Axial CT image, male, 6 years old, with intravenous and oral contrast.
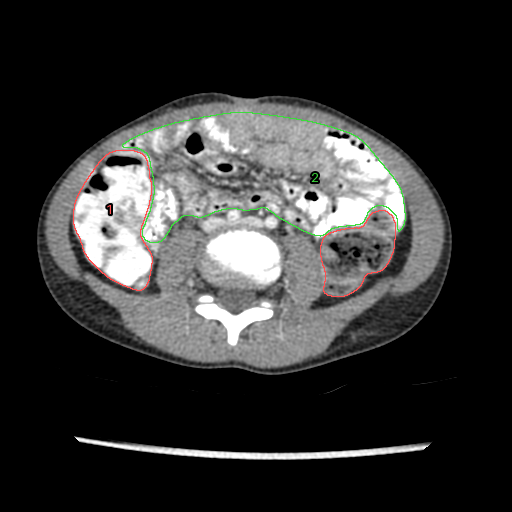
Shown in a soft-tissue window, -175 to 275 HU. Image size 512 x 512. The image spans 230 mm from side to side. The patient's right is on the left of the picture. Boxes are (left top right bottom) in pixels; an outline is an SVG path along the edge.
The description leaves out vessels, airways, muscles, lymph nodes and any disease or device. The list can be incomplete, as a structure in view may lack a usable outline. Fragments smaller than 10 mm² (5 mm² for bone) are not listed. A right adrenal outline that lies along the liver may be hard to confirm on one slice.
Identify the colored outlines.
1: large intestine
2: small intestine
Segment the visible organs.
- Small intestine: outline M230 112L307 120L357 136L401 189L405 212L402 228L398 231L396 216L382 205L373 207L362 223L335 227L320 236L299 229L264 207L249 210L227 208L202 217L184 215L161 241L145 240L142 228L154 193L150 162L142 150L123 147L122 144L167 124Z
- Large intestine: outline M115 150L142 153L149 169L151 195L140 235L151 253L152 263L149 280L141 290L122 285L102 273L84 253L73 224L74 203L80 189L98 162Z; outline M378 210L387 211L395 222L394 248L388 263L382 270L368 273L353 292L344 296L327 295L323 291L325 272L320 256L323 237L336 230L358 228L372 212Z
- Skeleton: outline M204 295L211 296L213 299L211 302L212 303L235 316L247 309L261 307L262 302H267L270 304L269 308L273 313L267 319L253 321L245 326L239 332L236 343L231 345L227 341V330L218 319H207L195 310V308L201 303L199 298Z; outline M242 229L258 232L276 245L279 252L278 263L280 270L277 277L272 281L258 283L238 271L228 268L223 269L206 251L210 241L220 234Z
- Outer skin contour: outline M200 93L248 97L283 95L312 100L378 132L419 166L445 207L451 232V251L441 289L431 307L414 326L392 341L368 351L300 371L263 374L231 368L190 367L152 357L93 333L62 309L48 289L38 258V221L50 190L81 154L106 135L159 106Z